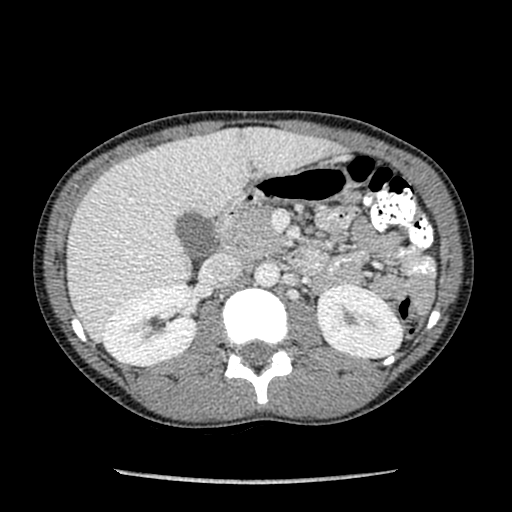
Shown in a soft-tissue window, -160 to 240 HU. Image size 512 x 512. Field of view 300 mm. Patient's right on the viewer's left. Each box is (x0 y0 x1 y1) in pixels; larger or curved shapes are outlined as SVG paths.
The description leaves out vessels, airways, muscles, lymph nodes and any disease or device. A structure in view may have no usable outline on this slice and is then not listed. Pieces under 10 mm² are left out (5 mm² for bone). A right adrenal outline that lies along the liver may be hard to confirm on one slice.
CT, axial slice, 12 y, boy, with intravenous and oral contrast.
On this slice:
- Vertebral canal: (240 339 271 364)
- Liver: outline M236 127L272 128L322 137L351 150L293 169L256 176L214 215L198 209L181 212L173 221L172 233L191 263L189 279L158 283L118 302L107 318L100 341L94 342L72 305L67 284V235L78 204L103 173L138 153Z; area 81.9 cm²
- Gallbladder: (174 211 217 255); area 5.2 cm²
- Stomach: outline M324 165H336L342 168L348 181L345 191L339 197L330 201L319 203L256 202L244 194V190L251 182L263 176L286 174Z; area 10.5 cm²
- Pancreas: (236 205 287 254); area 6.0 cm²
- Duodenum: outline M238 197L246 198L251 204L241 212L234 225L235 241L232 244L225 246L222 245L218 233L217 219L220 212L228 204Z; area 3.0 cm²
- Small bowel: outline M356 189L365 214L380 234L400 230L434 260L435 290L425 320L419 316L415 297L409 291L391 303L376 291L349 282L335 283L317 293L306 275L295 273L290 267L286 254L318 231L313 222L316 214L337 204L346 193Z; area 33.1 cm²
- Large bowel: outline M353 153L366 154L383 160L395 168L410 184L431 226L433 240L428 248L416 244L399 226L395 225L384 231L376 228L369 209L362 202V190L350 179L346 170V162Z; outline M405 294L411 295L415 315L422 323L420 329L412 340L406 339L405 326L395 309V304L397 300Z; area 17.4 cm²
- Right kidney: outline M169 283H181L189 287L192 306L190 315L197 324L190 345L182 352L147 367L132 366L117 360L103 344L104 332L114 310L146 290Z; area 20.2 cm²
- Left kidney: outline M346 284L371 291L383 299L396 314L401 324L402 339L390 354L375 358L349 355L333 347L323 336L316 312L318 300L329 288Z; area 16.9 cm²
- Bone: (72 320 85 340); outline M250 288L272 294L283 305L286 331L274 343L259 338L237 343L228 335L224 318L230 298L237 292Z; outline M278 352H283L288 357L291 370L285 375H277L273 377L268 382L266 389L267 398L264 403H260L258 401L255 388L251 382L242 377H229L226 374L230 358L232 356H236L242 365L250 369L257 376H259L271 366L272 358Z; (385 356 393 363); (428 311 439 326)
- Body surface (skin): outline M205 110H306L361 120L420 149L440 166L452 182L465 210L473 246V282L469 300L457 328L440 353L412 382L380 407L355 419L331 425L307 426L271 421L217 429L163 425L134 414L104 393L69 359L49 330L34 288L33 254L40 217L58 181L87 152L129 128L165 116Z